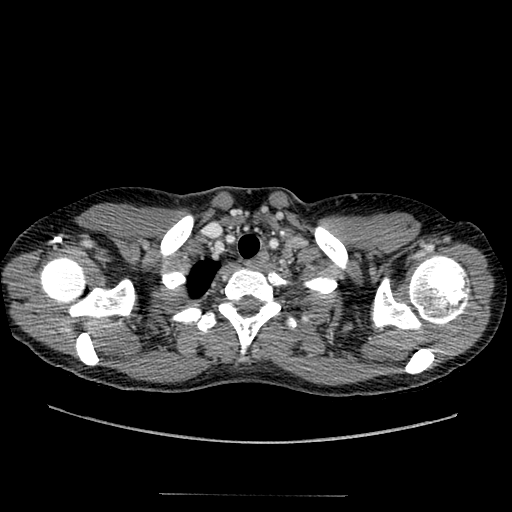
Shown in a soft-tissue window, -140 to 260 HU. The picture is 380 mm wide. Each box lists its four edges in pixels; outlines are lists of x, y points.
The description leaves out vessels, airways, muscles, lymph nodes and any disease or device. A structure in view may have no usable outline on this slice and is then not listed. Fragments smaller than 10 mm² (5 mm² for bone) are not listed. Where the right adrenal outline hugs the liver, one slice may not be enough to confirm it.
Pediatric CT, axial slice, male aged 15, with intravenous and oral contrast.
Structures:
Right lung: outline (207, 260) (212, 260) (216, 262) (218, 264) (218, 267) (215, 270) (207, 288) (201, 294) (193, 295) (190, 292) (190, 273) (199, 262) (205, 262)
Spinal canal: outline (245, 296) (254, 296) (257, 298) (259, 302) (257, 310) (249, 316) (244, 315) (240, 311) (238, 305) (239, 300)
Esophagus: outline (263, 251) (265, 251) (268, 255) (267, 260) (256, 268) (248, 267) (246, 263)
Bones: outline (60, 258) (67, 258) (75, 262) (83, 270) (86, 281) (82, 291) (73, 299) (66, 302) (58, 301) (51, 297) (44, 290) (41, 283) (41, 274) (44, 267) (53, 260); outline (126, 279) (131, 282) (134, 290) (133, 304) (127, 315) (116, 313) (96, 317) (89, 315) (72, 316) (70, 314) (70, 307) (83, 300) (95, 288) (110, 290); outline (82, 333) (88, 333) (92, 345) (94, 347) (93, 349) (98, 358) (97, 362) (94, 364) (85, 363) (77, 354) (75, 346) (76, 340); outline (188, 215) (192, 218) (192, 228) (190, 234) (175, 251) (165, 256) (161, 252) (160, 247) (163, 237) (168, 230) (182, 218); outline (172, 272) (182, 273) (185, 280) (173, 289) (170, 289) (163, 283) (162, 277) (165, 273); outline (191, 307) (197, 308) (200, 312) (201, 317) (211, 313) (213, 315) (215, 323) (205, 331) (203, 331) (197, 326) (196, 321) (184, 322) (175, 320) (173, 318) (179, 312); outline (242, 269) (260, 273) (272, 289) (272, 300) (280, 306) (279, 311) (260, 326) (243, 352) (241, 351) (242, 346) (235, 328) (220, 312) (218, 307) (221, 304) (230, 303) (236, 312) (245, 319) (256, 315) (267, 302) (250, 293) (244, 294) (238, 299) (228, 298) (224, 289) (233, 274); left=268, top=272, right=285, bottom=285; left=289, top=318, right=296, bottom=327; outline (318, 277) (329, 278) (334, 280) (336, 283) (335, 288) (329, 293) (325, 294) (317, 290) (314, 290) (306, 285) (306, 282); outline (318, 227) (322, 227) (327, 230) (343, 244) (347, 253) (345, 267) (342, 268) (338, 266) (318, 245) (315, 239) (315, 231); outline (385, 279) (388, 280) (389, 288) (394, 300) (398, 303) (405, 304) (416, 317) (420, 323) (418, 328) (406, 329) (390, 323) (381, 326) (377, 326) (375, 324) (373, 319) (374, 300) (378, 288); outline (420, 349) (433, 350) (431, 352) (434, 357) (433, 361) (425, 369) (419, 372) (410, 373) (406, 371) (405, 367) (413, 355); outline (435, 256) (449, 258) (458, 264) (464, 274) (462, 289) (467, 295) (467, 298) (463, 297) (459, 301) (461, 304) (466, 303) (462, 311) (442, 324) (423, 318) (411, 301) (409, 291) (414, 272) (423, 262)
Skin surface: outline (224, 186) (283, 188) (307, 201) (352, 193) (392, 194) (421, 202) (452, 220) (474, 225) (488, 241) (507, 282) (503, 312) (493, 336) (469, 362) (440, 379) (400, 393) (346, 397) (315, 395) (254, 382) (223, 383) (173, 393) (120, 391) (84, 381) (46, 363) (16, 337) (1, 293) (0, 260) (33, 223) (86, 196) (111, 188) (141, 187) (187, 194)